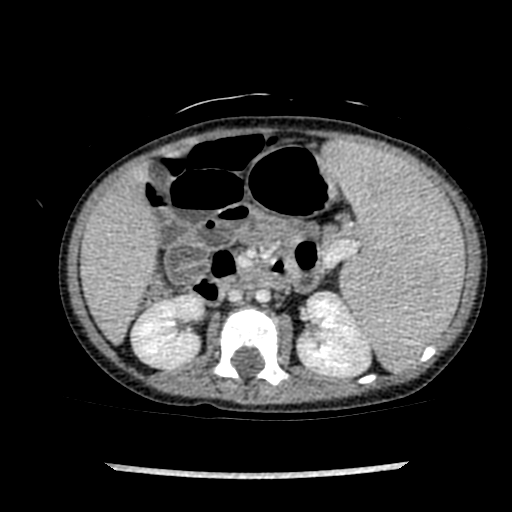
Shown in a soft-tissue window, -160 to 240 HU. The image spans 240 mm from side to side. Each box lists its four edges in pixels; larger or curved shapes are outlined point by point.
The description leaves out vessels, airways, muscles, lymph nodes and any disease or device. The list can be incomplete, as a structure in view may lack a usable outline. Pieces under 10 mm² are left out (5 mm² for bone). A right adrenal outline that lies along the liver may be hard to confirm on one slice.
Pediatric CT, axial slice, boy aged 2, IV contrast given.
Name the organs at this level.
Liver, right kidney, large intestine, gallbladder, small intestine, duodenum, spinal canal, stomach, left kidney and spleen.
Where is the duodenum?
Outline (221, 248) (227, 248) (235, 254) (237, 265) (236, 270) (239, 276) (229, 284) (223, 301) (216, 305) (210, 305) (192, 292) (191, 287) (206, 273) (212, 254); left=255, top=254, right=290, bottom=287.
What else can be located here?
- Liver: outline (143, 163) (145, 198) (157, 227) (157, 250) (149, 283) (123, 339) (115, 343) (95, 320) (86, 299) (81, 275) (82, 241) (88, 221) (103, 195) (117, 180); left=166, top=146, right=191, bottom=157
- Right kidney: outline (181, 295) (195, 296) (204, 305) (201, 316) (190, 325) (198, 335) (201, 347) (196, 356) (184, 365) (172, 369) (151, 367) (140, 360) (133, 350) (130, 337) (132, 326) (151, 305)
- Large intestine: outline (158, 274) (161, 278) (163, 285) (167, 289) (166, 294) (162, 298) (149, 305) (141, 306) (140, 304) (142, 299) (151, 281); outline (260, 131) (276, 135) (278, 142) (261, 151) (244, 170) (244, 188) (253, 209) (250, 219) (242, 222) (226, 222) (210, 216) (187, 219) (170, 211) (158, 211) (150, 205) (146, 185) (161, 194) (172, 188) (170, 170) (159, 158) (182, 158) (199, 142) (210, 138)
- Gallbladder: left=147, top=161, right=170, bottom=191
- Small intestine: outline (258, 209) (285, 220) (314, 221) (341, 228) (342, 238) (328, 250) (321, 264) (319, 283) (313, 290) (297, 292) (293, 289) (292, 262) (285, 253) (275, 252) (262, 258) (230, 245) (211, 249) (207, 253) (203, 273) (184, 287) (172, 284) (157, 270) (160, 250) (157, 216) (170, 214) (189, 223) (213, 219) (241, 225) (252, 220)
- Spinal canal: left=232, top=347, right=263, bottom=375
- Stomach: outline (288, 144) (300, 144) (309, 148) (335, 186) (334, 201) (320, 213) (301, 218) (275, 215) (256, 205) (248, 193) (246, 177) (253, 162) (264, 152)
- Left kidney: outline (319, 291) (335, 293) (357, 322) (371, 355) (371, 364) (362, 374) (354, 377) (323, 375) (312, 371) (299, 359) (296, 340) (311, 322) (306, 302) (312, 294)
- Spleen: outline (333, 140) (360, 142) (418, 168) (441, 190) (461, 228) (465, 263) (455, 312) (446, 328) (398, 372) (388, 370) (381, 363) (341, 290) (342, 268) (361, 251) (364, 235) (350, 202) (322, 156) (323, 146)
- Bones: outline (246, 309) (261, 312) (275, 326) (277, 332) (277, 364) (287, 377) (274, 385) (258, 376) (265, 367) (265, 360) (253, 344) (242, 344) (230, 357) (230, 364) (237, 374) (235, 378) (222, 376) (215, 371) (221, 359) (222, 347) (220, 341) (224, 326) (232, 314); left=360, top=375, right=375, bottom=383; left=421, top=347, right=434, bottom=360
- Skin surface: outline (267, 115) (346, 120) (409, 142) (435, 158) (457, 181) (474, 206) (487, 252) (481, 307) (459, 351) (436, 377) (418, 391) (366, 407) (298, 414) (240, 413) (209, 407) (165, 405) (144, 398) (113, 379) (90, 357) (74, 334) (60, 296) (60, 245) (75, 205) (94, 179) (129, 152) (181, 128) (219, 118)